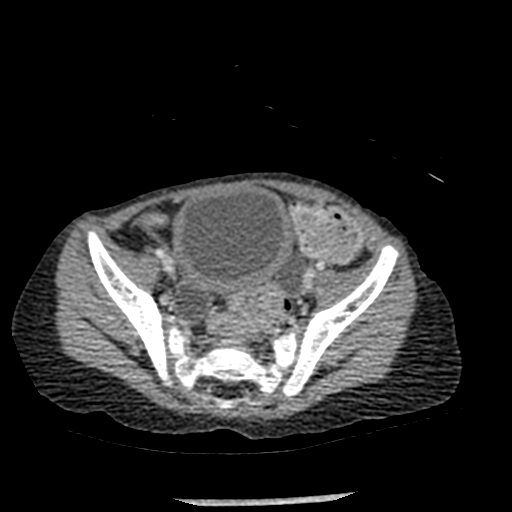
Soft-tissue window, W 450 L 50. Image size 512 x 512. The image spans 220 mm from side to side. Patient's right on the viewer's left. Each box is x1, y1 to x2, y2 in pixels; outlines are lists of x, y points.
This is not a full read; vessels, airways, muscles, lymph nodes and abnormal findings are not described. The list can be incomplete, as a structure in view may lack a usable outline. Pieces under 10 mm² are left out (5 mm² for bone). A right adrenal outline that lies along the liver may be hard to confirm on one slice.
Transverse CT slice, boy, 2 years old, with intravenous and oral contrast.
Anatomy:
Small intestine at x1=131 y1=208 x2=169 y2=231; outline [290, 198, 305, 202, 311, 202, 315, 205, 311, 215, 303, 227, 298, 240, 296, 239, 292, 220, 287, 207, 287, 201]. Urinary bladder: outline [240, 187, 262, 188, 282, 199, 293, 234, 293, 245, 283, 263, 269, 277, 216, 290, 195, 279, 180, 262, 172, 248, 172, 225, 180, 208, 190, 198]. Large intestine: outline [267, 280, 275, 281, 294, 306, 291, 316, 281, 327, 250, 340, 216, 336, 207, 330, 208, 320, 224, 307, 223, 295]; outline [325, 202, 332, 202, 344, 208, 356, 218, 364, 231, 363, 246, 358, 255, 348, 263, 335, 264, 320, 261, 304, 255, 300, 250, 299, 243, 308, 222, 316, 207]. Bones: outline [89, 232, 93, 232, 97, 236, 124, 275, 138, 288, 148, 293, 155, 303, 161, 316, 167, 379, 163, 379, 159, 375, 143, 340, 136, 332, 137, 330, 101, 282, 90, 254]; outline [172, 328, 175, 328, 185, 339, 182, 343, 183, 353, 193, 363, 206, 358, 216, 349, 233, 348, 248, 354, 258, 365, 268, 370, 277, 362, 274, 341, 291, 333, 294, 334, 296, 343, 294, 359, 286, 367, 280, 366, 277, 369, 281, 374, 280, 379, 270, 392, 263, 391, 262, 386, 254, 379, 229, 377, 224, 379, 201, 373, 195, 377, 189, 388, 183, 384, 176, 373, 175, 364, 179, 358, 170, 350, 168, 341]; outline [388, 245, 397, 252, 397, 256, 381, 291, 325, 348, 301, 388, 292, 395, 286, 395, 283, 388, 293, 374, 310, 321, 315, 314, 335, 305, 358, 287, 377, 263, 382, 249]. Skin surface: outline [248, 172, 285, 172, 319, 180, 345, 192, 402, 233, 423, 268, 445, 295, 451, 309, 461, 356, 460, 375, 452, 393, 438, 405, 415, 413, 277, 439, 253, 439, 225, 431, 186, 435, 150, 433, 104, 415, 72, 411, 50, 400, 36, 385, 24, 363, 14, 336, 13, 317, 23, 288, 56, 236, 87, 212, 146, 192, 213, 176].